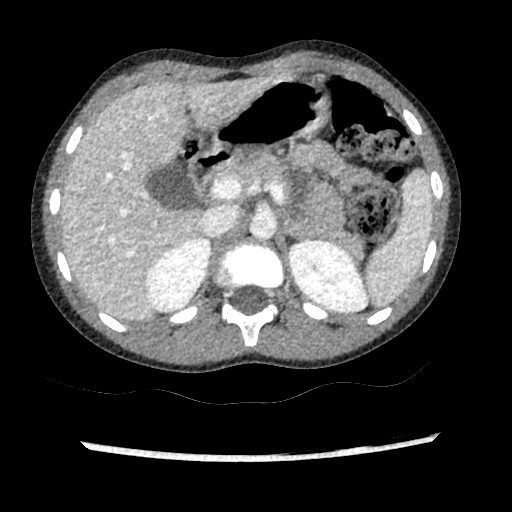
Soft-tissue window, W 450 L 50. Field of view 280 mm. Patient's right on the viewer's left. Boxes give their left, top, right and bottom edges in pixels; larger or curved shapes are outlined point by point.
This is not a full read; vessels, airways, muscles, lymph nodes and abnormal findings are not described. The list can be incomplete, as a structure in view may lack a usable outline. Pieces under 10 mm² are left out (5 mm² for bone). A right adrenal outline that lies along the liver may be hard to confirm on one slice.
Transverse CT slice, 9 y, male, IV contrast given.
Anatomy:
| Organ or tissue | Where |
|---|---|
| Liver | outline (260, 77) (273, 78) (274, 81) (216, 126) (191, 128) (179, 139) (175, 161) (152, 167) (143, 176) (143, 191) (165, 212) (187, 214) (202, 208) (202, 234) (173, 244) (145, 270) (143, 291) (148, 306) (154, 311) (152, 318) (131, 322) (107, 314) (80, 287) (66, 257) (62, 237) (61, 205) (66, 178) (86, 131) (107, 105) (140, 86) (157, 82) (205, 83) |
| Gallbladder | left=143, top=166, right=199, bottom=213 |
| Right kidney | outline (197, 237) (206, 238) (210, 243) (209, 259) (201, 283) (191, 298) (179, 309) (171, 312) (158, 311) (151, 306) (146, 294) (146, 277) (149, 269) (170, 249) (185, 240) |
| Large bowel | left=178, top=129, right=205, bottom=162; outline (332, 76) (352, 78) (376, 92) (399, 116) (417, 144) (418, 154) (398, 187) (397, 220) (389, 235) (378, 243) (362, 240) (346, 222) (347, 199) (369, 186) (374, 167) (362, 158) (343, 155) (334, 143) (328, 91) |
| Duodenum | outline (211, 142) (220, 148) (239, 156) (228, 162) (215, 177) (211, 186) (212, 205) (206, 208) (201, 203) (199, 191) (190, 172) (189, 165) (191, 161) |
| Stomach | outline (299, 75) (316, 77) (323, 88) (327, 115) (318, 128) (253, 153) (237, 153) (213, 141) (218, 128) (264, 90) (276, 82) |
| Pancreas | outline (255, 154) (273, 154) (281, 160) (290, 177) (290, 193) (285, 192) (282, 185) (277, 180) (260, 183) (245, 183) (227, 172) (226, 168) (232, 162); outline (296, 223) (307, 226) (321, 234) (330, 234) (339, 231) (346, 231) (353, 234) (362, 242) (364, 246) (365, 257) (363, 261) (359, 266) (350, 252) (341, 244) (335, 241) (320, 237) (311, 237) (301, 240) (292, 237) (288, 233) (288, 229) (293, 224) |
| Vertebral canal | left=231, top=285, right=265, bottom=312 |
| Small bowel | outline (309, 139) (326, 140) (349, 162) (371, 169) (366, 187) (348, 195) (344, 200) (345, 227) (341, 230) (316, 230) (301, 220) (290, 203) (293, 182) (283, 157) (291, 146) |
| Left kidney | outline (311, 239) (332, 242) (344, 249) (352, 258) (368, 299) (363, 309) (351, 312) (334, 311) (314, 303) (301, 291) (292, 274) (289, 250) (294, 244) |
| Spleen | outline (416, 168) (422, 168) (427, 173) (431, 188) (432, 220) (427, 245) (416, 273) (405, 288) (387, 305) (375, 307) (366, 286) (366, 267) (373, 253) (398, 229) (403, 208) (402, 185) (406, 176) |
| Bone | left=50, top=190, right=60, bottom=212; left=58, top=254, right=70, bottom=279; left=66, top=128, right=81, bottom=152; left=100, top=313, right=124, bottom=331; left=171, top=306, right=196, bottom=323; left=215, top=244, right=282, bottom=287; outline (226, 304) (228, 304) (235, 310) (246, 316) (256, 314) (270, 305) (273, 305) (275, 307) (276, 312) (269, 321) (261, 326) (259, 329) (256, 342) (253, 345) (247, 345) (244, 342) (242, 332) (239, 326) (235, 323) (227, 321) (223, 317) (222, 309); left=304, top=303, right=326, bottom=319; left=368, top=308, right=390, bottom=323; left=404, top=111, right=421, bottom=133; left=423, top=242, right=435, bottom=270; left=430, top=172, right=442, bottom=197 |
| Body surface (skin) | outline (298, 40) (336, 42) (372, 58) (424, 106) (440, 129) (455, 163) (461, 211) (453, 259) (432, 301) (407, 328) (382, 345) (349, 361) (311, 369) (248, 363) (195, 373) (168, 371) (128, 361) (88, 340) (66, 320) (51, 300) (38, 273) (32, 250) (30, 216) (36, 174) (46, 149) (66, 117) (106, 69) (139, 52) (173, 48) (213, 56) (242, 56) |